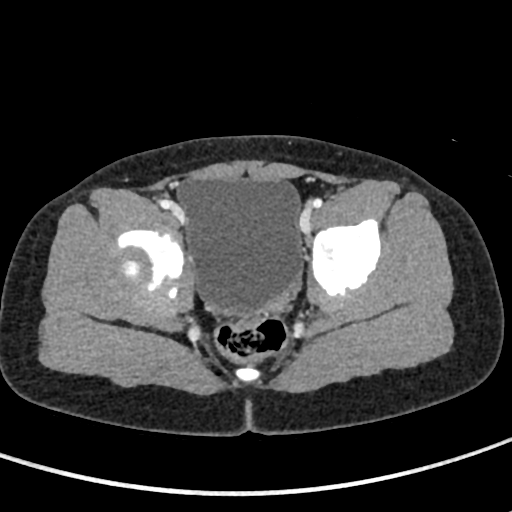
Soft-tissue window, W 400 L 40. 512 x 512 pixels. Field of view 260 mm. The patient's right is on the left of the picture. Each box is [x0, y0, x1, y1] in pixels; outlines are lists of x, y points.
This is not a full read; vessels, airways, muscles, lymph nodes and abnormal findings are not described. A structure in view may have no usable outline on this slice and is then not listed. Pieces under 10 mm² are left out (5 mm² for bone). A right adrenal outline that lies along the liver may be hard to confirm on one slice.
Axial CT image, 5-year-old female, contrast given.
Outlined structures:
Urinary bladder: outline 190,175 282,178 297,188 303,254 301,274 290,289 260,313 231,315 215,311 203,303 185,233 186,217 175,192 177,184. Rectum at outline 271,316 279,317 287,329 287,343 278,353 259,362 237,364 226,359 216,349 213,333 221,323. Right femoral head at [122, 259, 140, 277]. The other bones are at outline 132,230 149,230 160,235 168,236 181,251 183,261 180,273 175,277 167,276 155,287 150,287 152,280 152,261 147,252 136,245 122,246 119,243 119,238 124,233; [239, 368, 256, 379]; outline 366,220 372,220 377,225 379,254 375,265 359,286 339,294 330,294 314,275 312,262 315,239 319,233 329,228 353,226. Skin surface at outline 257,134 314,138 389,158 426,179 466,210 489,253 504,311 501,351 494,368 480,384 443,403 366,425 297,435 185,437 135,431 59,413 27,401 1,381 1,278 23,230 44,205 98,169 126,156 185,140.